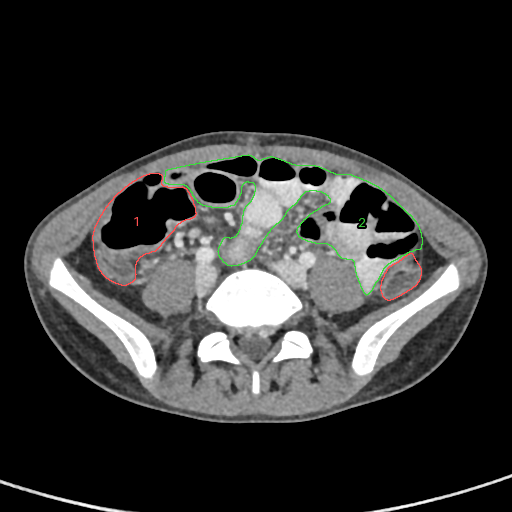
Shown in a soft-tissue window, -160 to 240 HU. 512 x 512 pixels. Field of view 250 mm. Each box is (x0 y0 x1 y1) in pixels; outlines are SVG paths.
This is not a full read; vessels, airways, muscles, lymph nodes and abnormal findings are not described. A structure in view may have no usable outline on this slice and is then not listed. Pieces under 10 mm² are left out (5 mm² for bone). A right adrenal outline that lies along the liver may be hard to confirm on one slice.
Axial CT image, 9-year-old male, with contrast.
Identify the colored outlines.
1: large intestine
2: small intestine
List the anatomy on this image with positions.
Large intestine: outline M149 173L161 174L164 186L186 188L196 214L179 223L155 251L141 256L135 265V279L121 285L106 278L99 270L92 235L100 215L113 197L129 183Z; (380 253 421 300)
Small intestine: outline M248 154L258 160L272 156L296 165H315L336 174H351L378 186L416 221L422 237L421 248L389 263L366 295L351 259L341 258L326 243H315L298 236L296 230L303 219L330 201L324 193L310 190L270 230L250 260L227 265L219 257L218 247L224 237H233L238 232L243 210L254 194V184L247 181L242 185L234 205L211 207L197 202L185 185L165 183V170Z
Bones: outline M58 258L74 281L95 302L125 320L144 335L152 349L156 366L150 377H145L139 373L123 342L112 329L88 309L50 284V273L54 262Z; (198 332 238 363); outline M243 270H259L280 279L297 297L301 307L275 325L233 326L223 322L206 305L227 277Z; (252 372 259 393); (274 331 312 361); outline M450 265H453L457 271L458 286L416 311L397 327L381 347L373 368L367 373L358 374L354 370L352 362L362 336L375 323L419 297Z
Skin surface: outline M226 131L301 134L352 148L393 168L471 225L486 254L483 289L461 338L430 374L389 397L316 419L282 423H225L176 415L122 399L93 383L61 354L38 318L26 283L25 251L35 228L56 207L119 168L180 140Z